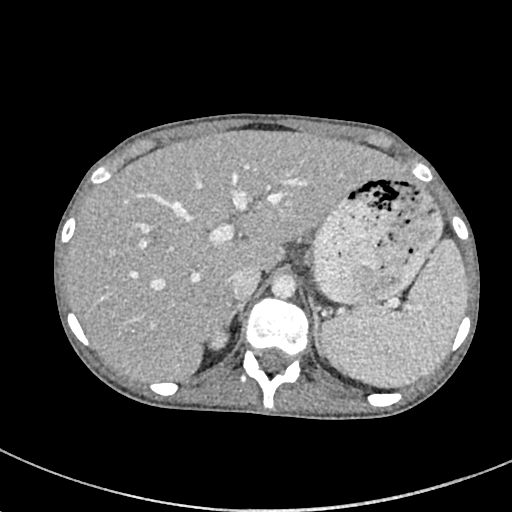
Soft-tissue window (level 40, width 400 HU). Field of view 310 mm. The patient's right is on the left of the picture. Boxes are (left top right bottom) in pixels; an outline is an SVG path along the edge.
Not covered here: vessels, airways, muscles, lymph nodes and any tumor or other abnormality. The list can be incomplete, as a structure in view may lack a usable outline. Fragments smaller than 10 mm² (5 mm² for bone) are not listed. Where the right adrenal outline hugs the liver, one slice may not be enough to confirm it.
Transverse CT slice, girl aged 15, contrast given.
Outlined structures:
Spinal canal: outline M271 351L279 355L283 361L281 369L275 372H268L263 367L261 362L265 354Z
Liver: outline M248 131L303 133L353 142L388 156L417 179L392 175H369L357 179L324 211L303 241L285 244L283 258L271 270L241 268L236 271L230 281L235 304L220 328L203 343L201 359L185 379L151 382L116 372L92 349L66 295L62 249L74 235L82 202L93 187L109 180L131 162L164 146L204 135Z
Spleen: outline M445 239H450L457 247L467 283L465 312L445 357L423 377L398 387L370 385L333 367L322 350V323L332 316L372 304L404 311L409 305L412 286L436 247Z
Stomach: outline M367 177L404 178L422 185L441 211L443 228L427 261L401 293L374 302L340 303L318 290L306 269L304 255L323 215L356 182Z
Right adrenal gland: outline M250 296V298L244 305L242 318L240 319V316L236 314L231 320L228 330L227 323L231 312L237 307L239 303L244 302Z
Left adrenal gland: outline M309 295L311 296L318 315L317 339L321 351V356L318 354L314 342V317L308 299Z
Right kidney: outline M221 330L226 331L230 334L226 344L220 350H210L207 345L208 340L214 334Z
Bones: (61 218 74 241); outline M69 314H73L75 316L87 340V344L82 342L72 331L68 323Z; (92 168 110 183); outline M154 383H173L177 386V388L172 394L162 395L155 392L150 387Z; (242 376 245 380); outline M247 351H250L252 353L258 364V368L265 374L270 381L277 375H283L286 369L295 361H297L298 363V376L292 382H282L277 386L273 393V404L271 407H266L264 405V393L260 384L255 378L247 373L243 365L245 354Z; outline M267 298L292 304L303 312L307 320V332L305 334L307 341L303 349L294 354H289L274 345L259 348L250 343L246 332L251 311L256 304Z; outline M394 393L399 394L400 398L396 402L386 406H374L370 403L368 399V397L372 394Z; (413 164 431 181); outline M466 317L469 320L468 332L463 341L455 349H453L452 347L459 326L462 320Z; (453 217 467 239)
Skin surface: outline M235 113L315 116L384 128L429 162L463 211L475 241L479 268L475 330L454 371L416 405L392 415L366 419H311L157 407L110 387L74 350L64 331L56 302L54 245L60 220L86 173L104 155L134 134L180 120Z